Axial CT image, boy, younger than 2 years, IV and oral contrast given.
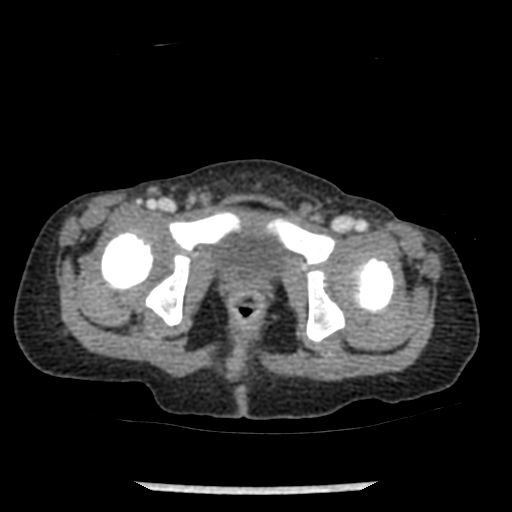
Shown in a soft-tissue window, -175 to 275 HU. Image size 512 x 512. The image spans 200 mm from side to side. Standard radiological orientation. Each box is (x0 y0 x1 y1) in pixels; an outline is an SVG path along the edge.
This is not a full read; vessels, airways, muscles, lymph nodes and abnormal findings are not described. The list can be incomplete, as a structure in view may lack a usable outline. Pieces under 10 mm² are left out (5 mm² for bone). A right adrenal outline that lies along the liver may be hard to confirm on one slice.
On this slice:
Bladder at outline M244 224L261 226L282 245L284 259L281 269L276 275L266 278L232 279L217 272L215 259L221 242L226 237L237 233Z. Rectum: outline M239 288H253L259 291L264 296L266 301L265 313L260 323L254 330L247 334L238 332L230 322L227 314L226 303L228 296L231 292Z. Upper right femur: outline M124 233L133 234L144 244L148 245L153 260L143 280L128 288H119L103 276L101 265L103 253L108 243Z. Head of the left femur at outline M371 258L385 262L393 279V290L389 301L384 307L377 310H369L364 308L360 304L358 298L362 288V280L360 276L365 265Z. Remaining bones: outline M177 255H183L189 259L188 275L182 299L181 320L177 324L169 325L161 316L146 305V298L155 287L174 272V258Z; outline M220 213L233 214L239 221L238 227L228 231L213 243H197L190 250H187L183 248L172 236L169 227L172 223L192 222Z; outline M278 219L294 224L313 234L327 236L332 239L334 245L327 258L321 262L309 264L303 254L289 249L281 240L280 236L268 227L270 223Z; outline M316 270L323 273V290L329 299L342 312L344 318L343 327L337 329L319 341L310 339L306 333L309 317L307 275L309 272Z. Body surface (skin): outline M239 159L271 160L299 168L377 202L447 240L463 266L478 315L475 349L450 385L418 399L361 402L318 418L247 421L172 413L137 385L59 377L41 370L27 358L14 327L16 295L30 250L44 224L59 208L91 192L130 186Z.